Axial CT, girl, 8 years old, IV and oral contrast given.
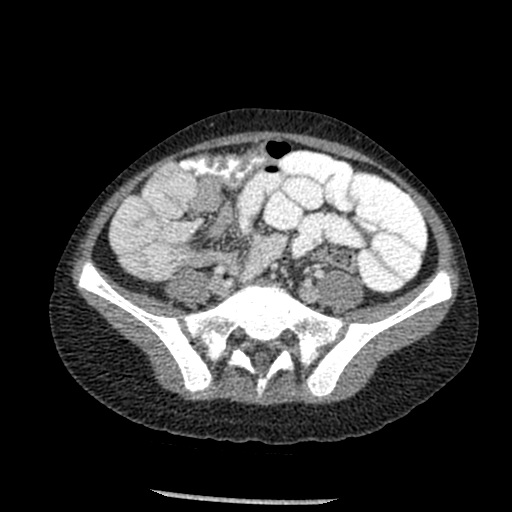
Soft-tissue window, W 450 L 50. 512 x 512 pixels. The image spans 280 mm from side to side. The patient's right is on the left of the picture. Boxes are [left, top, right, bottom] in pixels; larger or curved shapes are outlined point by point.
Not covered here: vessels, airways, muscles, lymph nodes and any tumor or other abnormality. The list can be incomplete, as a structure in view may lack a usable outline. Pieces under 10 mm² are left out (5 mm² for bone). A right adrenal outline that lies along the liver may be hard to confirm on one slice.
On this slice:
The small intestine is at outline 269,139 373,165 400,185 421,212 427,231 425,253 412,279 392,292 375,291 364,281 357,253 347,245 332,241 319,243 311,256 304,260 296,261 282,255 255,277 243,282 207,263 190,259 169,278 151,283 135,277 118,262 109,240 111,218 120,202 156,168 173,162 192,178 220,181 228,190 234,190 249,181 266,163 268,158 260,146. Large intestine at outline 254,142 261,147 262,154 267,160 266,163 249,176 233,183 228,179 189,175 180,165 180,161 191,154 239,154; [313, 243, 358, 275]. The skeleton is at outline 88,262 114,291 134,306 155,316 175,318 187,342 205,364 210,374 210,381 206,387 194,391 188,389 174,357 149,326 117,304 79,285 82,269; outline 252,286 283,290 307,308 338,319 342,325 333,340 315,348 317,354 308,364 302,361 299,333 288,327 275,337 259,339 251,337 245,327 238,325 227,335 224,349 213,359 209,355 209,346 192,335 184,318 213,309; [229, 350, 253, 371]; [258, 379, 265, 393]; [268, 350, 291, 377]; outline 441,271 449,277 451,293 449,298 417,311 369,339 344,366 329,393 319,396 311,391 308,386 309,378 327,354 346,336 351,324 380,322 397,313 411,303. The outer skin contour is at outline 241,108 311,111 340,120 362,132 425,185 447,214 461,242 477,304 477,336 471,355 462,369 431,397 399,419 367,435 335,442 268,445 190,439 163,433 119,415 92,397 68,372 56,349 49,320 56,268 72,232 89,206 123,170 167,137 208,116.